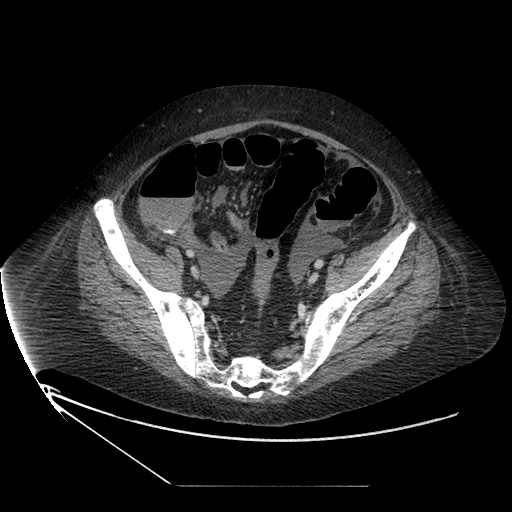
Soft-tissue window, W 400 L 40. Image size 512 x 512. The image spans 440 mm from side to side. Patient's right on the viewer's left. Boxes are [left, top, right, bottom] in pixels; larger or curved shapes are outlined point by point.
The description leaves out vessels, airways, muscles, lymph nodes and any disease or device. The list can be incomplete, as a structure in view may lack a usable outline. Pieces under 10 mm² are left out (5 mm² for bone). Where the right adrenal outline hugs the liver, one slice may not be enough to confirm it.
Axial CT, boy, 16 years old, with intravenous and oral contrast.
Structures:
Large intestine: outline 190,140 197,143 194,153 197,183 189,217 183,225 173,230 166,231 152,227 141,212 138,188 167,150; outline 298,137 313,139 321,146 326,177 279,240 279,255 268,285 269,296 261,304 261,318 254,320 256,209 262,193 273,179 286,143; outline 353,165 363,165 371,170 378,183 377,193 370,205 349,223 336,230 324,229 316,220 313,202 317,197 326,195 336,184 342,172; 92.2 cm². Small intestine: outline 258,132 266,132 282,140 279,156 271,165 258,167 249,159 244,168 230,169 222,160 219,170 214,176 207,178 200,175 197,152 202,142 221,142 229,136 242,138 248,134; outline 215,229 220,230 227,238 232,249 229,253 222,253 210,245 207,235 209,232; outline 226,210 231,210 240,218 243,224 243,229 241,233 234,232 230,227 224,215 224,212; 24.7 cm². The bones are at outline 103,199 112,202 131,259 142,276 160,291 173,292 182,299 188,298 197,303 209,339 208,355 218,370 226,369 235,358 246,356 258,357 273,370 282,370 299,360 304,353 306,323 311,314 330,294 347,289 360,280 378,255 411,222 415,227 393,271 352,310 340,327 327,357 304,380 287,387 288,392 284,395 272,391 269,381 249,387 233,380 231,387 243,396 238,397 224,387 213,387 204,378 190,375 178,365 147,296 108,248 94,210 96,203; [250, 391, 262, 398]. The skin surface is at outline 234,84 293,86 327,92 359,107 397,138 499,278 505,309 497,338 484,355 394,397 279,430 186,419 134,403 71,375 37,375 30,369 16,342 2,301 1,263 144,119 193,92.